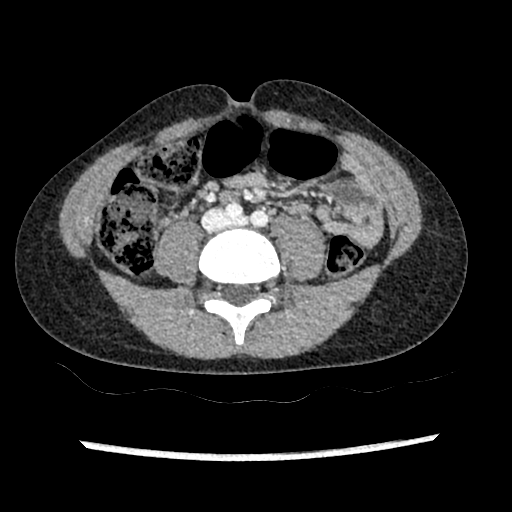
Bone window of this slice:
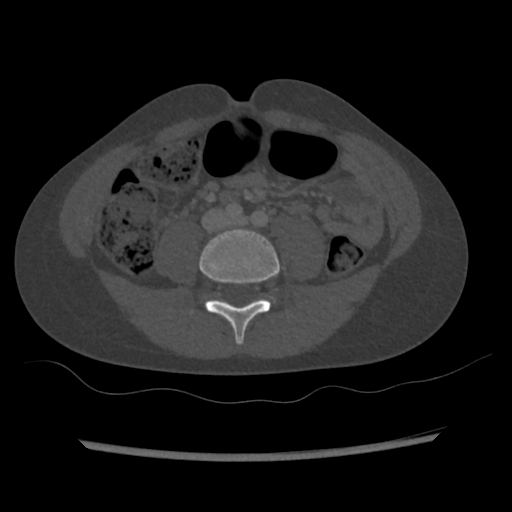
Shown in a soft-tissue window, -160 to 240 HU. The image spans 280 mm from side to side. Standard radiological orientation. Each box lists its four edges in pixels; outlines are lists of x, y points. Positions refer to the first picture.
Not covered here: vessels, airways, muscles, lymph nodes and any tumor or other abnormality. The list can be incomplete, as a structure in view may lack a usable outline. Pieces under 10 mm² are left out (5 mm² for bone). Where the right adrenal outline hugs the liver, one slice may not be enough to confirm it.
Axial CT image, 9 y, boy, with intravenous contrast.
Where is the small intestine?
At left=218, top=171, right=268, bottom=205; outline (343, 152) (364, 170) (383, 201) (384, 233) (380, 241) (370, 249) (348, 233) (326, 232) (307, 211) (288, 213) (286, 208) (302, 203) (314, 207) (323, 204) (332, 206) (335, 203) (334, 199) (319, 187) (319, 183) (334, 171); about 16.9 cm² on this slice.
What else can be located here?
- Large intestine: outline (233, 115) (257, 120) (267, 135) (274, 128) (285, 127) (324, 136) (339, 149) (337, 163) (321, 177) (299, 181) (273, 171) (266, 152) (262, 150) (252, 165) (232, 177) (215, 179) (202, 171) (193, 186) (185, 191) (157, 187) (164, 216) (157, 236) (155, 267) (149, 276) (142, 279) (125, 273) (105, 256) (95, 239) (98, 212) (116, 173) (154, 146) (183, 137) (198, 137) (214, 122); left=324, top=233, right=366, bottom=279; about 49.0 cm² on this slice
- Skeleton: outline (232, 229) (251, 231) (263, 236) (275, 251) (280, 266) (279, 271) (274, 276) (262, 281) (245, 283) (216, 281) (204, 274) (199, 268) (199, 261) (205, 246) (218, 234); outline (210, 299) (221, 300) (236, 307) (242, 307) (258, 299) (266, 299) (270, 302) (270, 308) (266, 312) (256, 314) (249, 321) (244, 331) (243, 342) (241, 344) (238, 344) (236, 343) (233, 328) (230, 323) (219, 314) (209, 312) (206, 309) (204, 304) (207, 300)
- Outer skin contour: outline (274, 80) (305, 82) (338, 96) (416, 156) (448, 193) (463, 227) (467, 264) (459, 297) (439, 328) (416, 346) (370, 363) (243, 375) (177, 373) (115, 364) (78, 353) (50, 336) (26, 307) (15, 271) (20, 227) (43, 186) (127, 117) (163, 94) (185, 86) (210, 85) (244, 98)